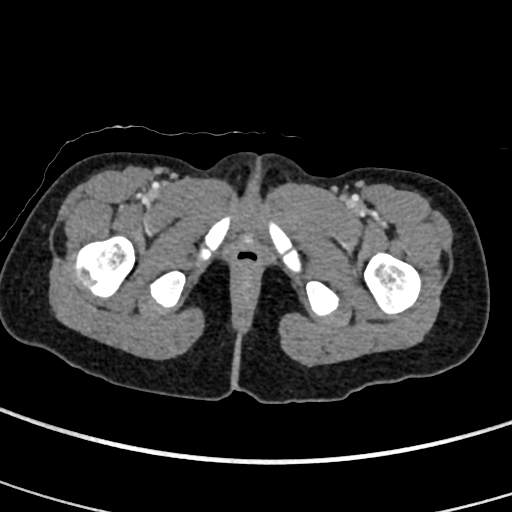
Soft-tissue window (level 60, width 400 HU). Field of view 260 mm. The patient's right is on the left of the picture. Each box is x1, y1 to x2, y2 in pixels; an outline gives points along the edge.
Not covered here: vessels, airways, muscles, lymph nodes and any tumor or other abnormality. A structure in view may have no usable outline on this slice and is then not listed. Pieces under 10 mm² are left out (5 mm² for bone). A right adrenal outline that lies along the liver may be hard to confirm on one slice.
Axial CT, girl, 5 years old, with contrast.
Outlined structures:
- Rectum: x1=238 y1=275 x2=253 y2=287
- Right proximal femur: outline [114, 236, 124, 236, 131, 242, 135, 260, 132, 268, 116, 291, 108, 297, 101, 297, 93, 294, 80, 284, 74, 272, 74, 264, 80, 250, 86, 244]
- Left proximal femur: outline [378, 253, 389, 254, 409, 264, 420, 278, 420, 289, 416, 301, 410, 307, 398, 313, 390, 314, 384, 312, 377, 304, 364, 279, 366, 266]
- Other bones: x1=150 y1=271 x2=185 y2=307; outline [224, 218, 229, 219, 227, 230, 217, 247, 212, 250, 206, 243, 206, 236, 211, 228]; outline [271, 223, 275, 224, 284, 233, 291, 244, 291, 246, 283, 253, 280, 253, 278, 251, 273, 242, 270, 234]; x1=283 y1=250 x2=299 y2=271; x1=306 y1=281 x2=338 y2=315
- Skin surface: outline [242, 151, 279, 154, 321, 175, 365, 167, 408, 170, 435, 178, 453, 190, 475, 224, 489, 280, 487, 324, 473, 352, 458, 365, 437, 375, 371, 387, 336, 401, 269, 404, 244, 395, 207, 401, 158, 395, 108, 383, 20, 342, 1, 329, 1, 260, 37, 199, 68, 167, 86, 157, 107, 152, 161, 154, 206, 165]